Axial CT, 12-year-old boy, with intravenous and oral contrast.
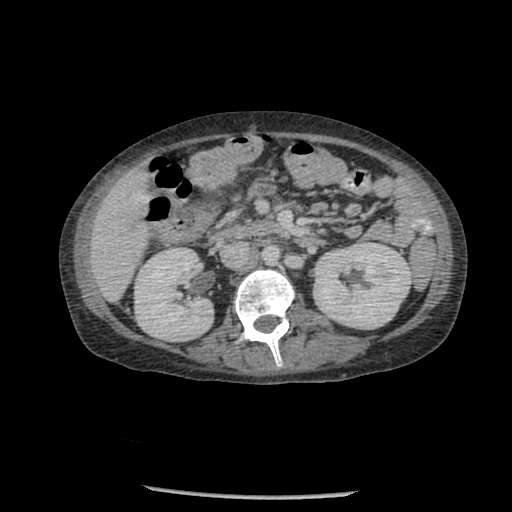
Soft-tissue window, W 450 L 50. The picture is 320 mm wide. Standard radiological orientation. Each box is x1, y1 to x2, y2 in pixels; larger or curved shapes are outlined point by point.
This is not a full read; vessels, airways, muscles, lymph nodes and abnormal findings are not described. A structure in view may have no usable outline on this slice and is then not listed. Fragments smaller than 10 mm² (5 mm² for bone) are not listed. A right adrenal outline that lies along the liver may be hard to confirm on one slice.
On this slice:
Spinal canal at x1=255 y1=314 x2=277 y2=333. Liver at outline [148, 159, 148, 208, 145, 218, 150, 225, 150, 236, 127, 286, 119, 299, 112, 303, 102, 295, 94, 276, 91, 261, 92, 229, 110, 190, 127, 172]. Pancreas: x1=247 y1=218 x2=278 y2=231. Duodenum at outline [243, 225, 258, 233, 267, 232, 281, 226, 289, 236, 284, 237, 277, 233, 270, 232, 260, 237, 251, 236, 244, 238, 227, 238, 220, 236, 214, 239, 210, 238, 211, 235, 222, 230]; x1=293 y1=237 x2=327 y2=246. Small intestine at outline [154, 194, 165, 195, 180, 206, 187, 206, 195, 199, 206, 196, 222, 196, 224, 199, 221, 209, 211, 223, 197, 236, 188, 241, 172, 245, 158, 245, 154, 243, 154, 229, 148, 217, 151, 197]; x1=245 y1=175 x2=275 y2=198; outline [357, 167, 369, 170, 374, 179, 386, 173, 412, 180, 427, 206, 434, 232, 432, 234, 418, 233, 405, 247, 376, 239, 358, 239, 380, 217, 394, 220, 396, 212, 390, 197, 381, 199, 372, 194, 361, 197, 338, 186]. Large intestine at outline [242, 133, 261, 134, 268, 136, 269, 140, 259, 156, 222, 187, 212, 192, 196, 192, 187, 203, 181, 203, 167, 193, 151, 191, 149, 176, 151, 161, 154, 158, 167, 156, 185, 166, 194, 152, 212, 148, 227, 137]; x1=284 y1=141 x2=347 y2=188; x1=409 y1=235 x2=436 y2=291. Right kidney at outline [172, 247, 189, 248, 198, 259, 194, 269, 184, 279, 181, 293, 186, 297, 203, 296, 214, 309, 210, 328, 204, 334, 182, 342, 152, 337, 138, 325, 134, 316, 133, 288, 139, 271, 155, 254]. The left kidney is at outline [366, 242, 380, 243, 397, 252, 406, 261, 411, 276, 409, 290, 394, 317, 383, 327, 371, 330, 349, 327, 328, 317, 315, 302, 312, 287, 316, 263, 322, 256]. Bones: outline [258, 270, 271, 270, 282, 275, 293, 291, 293, 298, 284, 312, 288, 328, 278, 340, 277, 349, 281, 358, 280, 365, 276, 363, 270, 347, 265, 342, 251, 340, 243, 336, 244, 326, 235, 309, 238, 288, 250, 274] with a hole [267, 313, 278, 315, 283, 319, 269, 334, 259, 332, 253, 327, 254, 320]. The skin surface is at outline [248, 110, 315, 114, 357, 126, 407, 152, 441, 185, 463, 227, 467, 273, 455, 321, 446, 337, 432, 351, 395, 369, 340, 381, 256, 385, 200, 381, 131, 369, 96, 355, 83, 343, 70, 317, 58, 263, 62, 228, 82, 190, 110, 160, 151, 134, 207, 114].